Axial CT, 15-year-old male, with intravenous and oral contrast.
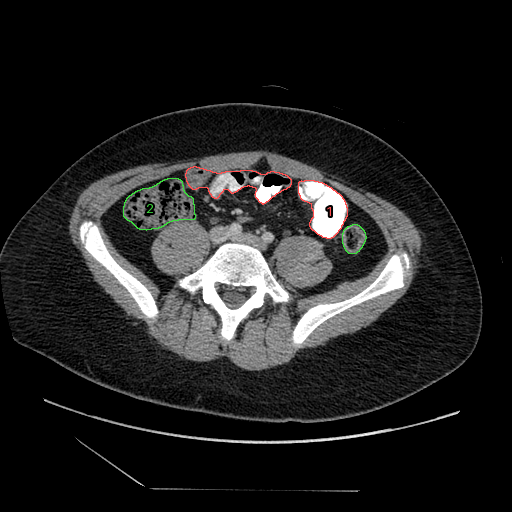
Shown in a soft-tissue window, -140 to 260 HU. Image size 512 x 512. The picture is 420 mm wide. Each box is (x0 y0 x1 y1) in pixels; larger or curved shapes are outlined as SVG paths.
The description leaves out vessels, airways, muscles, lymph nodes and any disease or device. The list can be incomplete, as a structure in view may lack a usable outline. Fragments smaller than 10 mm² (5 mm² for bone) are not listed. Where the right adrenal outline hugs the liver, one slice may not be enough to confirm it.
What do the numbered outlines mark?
1: small intestine
2: large intestine
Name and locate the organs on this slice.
Small intestine: outline M193 166L217 173L252 170L265 174L274 171L287 175L291 179V184L263 204L255 197L256 189L248 185L233 193L224 189L217 198H214L206 187L192 189L188 185L185 173L188 168Z; (298 180 347 238)
Large intestine: outline M167 178H178L182 181L184 191L193 198L195 218L173 220L158 228L146 230L137 228L123 216V206L126 198L137 190L151 187Z; (342 224 366 253)
Bones: outline M89 222L97 228L103 244L115 262L142 284L151 294L157 310L155 315L151 317L147 316L129 291L86 249V240H82L80 236V228L84 223Z; outline M225 244H242L256 249L274 279L288 295L286 301H276L266 292L263 303L251 309L239 321L229 339L221 333L222 319L219 313L210 303L203 300V288L199 286L191 291L180 285L181 280L196 272Z with a hole M216 281L234 285H254L256 291L241 307L231 310L216 293L214 287Z; outline M394 255L399 257L403 271V285L400 288L381 293L336 313L313 329L301 343L294 342L293 332L302 317L311 308L320 304L342 302L356 296L375 281Z; (403 254 408 267)
Skin surface: outline M230 102L299 108L340 118L384 140L423 175L461 233L481 292V327L477 342L470 355L453 372L412 397L360 417L317 424L261 423L172 409L133 399L84 379L17 341L2 296L0 250L29 208L85 152L121 130L169 112Z